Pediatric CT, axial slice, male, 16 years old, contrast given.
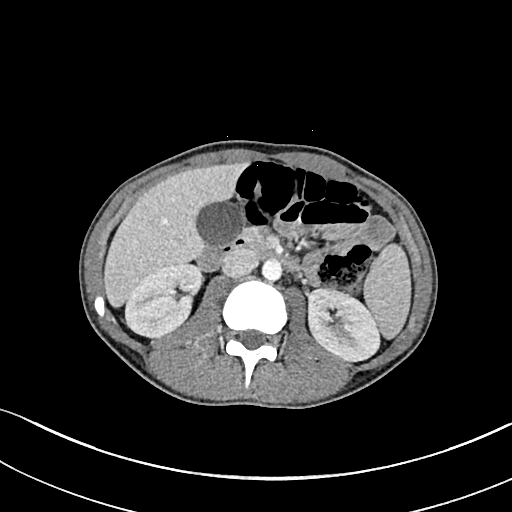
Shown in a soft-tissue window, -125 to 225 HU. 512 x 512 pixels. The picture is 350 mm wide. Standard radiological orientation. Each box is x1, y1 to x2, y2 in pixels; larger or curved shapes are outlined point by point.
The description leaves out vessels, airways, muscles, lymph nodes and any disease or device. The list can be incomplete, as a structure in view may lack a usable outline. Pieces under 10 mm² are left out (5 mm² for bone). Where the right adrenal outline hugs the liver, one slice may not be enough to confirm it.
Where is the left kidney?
Outline [318, 288, 339, 290, 362, 303, 371, 315, 379, 334, 379, 346, 373, 354, 361, 361, 347, 361, 316, 341, 308, 326, 307, 308, 310, 292].
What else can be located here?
Liver: outline [242, 162, 248, 163, 236, 177, 230, 195, 203, 203, 195, 213, 193, 228, 202, 244, 196, 255, 146, 273, 122, 304, 113, 306, 105, 290, 106, 258, 119, 226, 138, 199, 154, 185, 185, 170]
Right kidney: outline [179, 263, 193, 264, 202, 275, 199, 290, 191, 297, 188, 316, 177, 328, 159, 337, 146, 337, 134, 332, 125, 319, 125, 307, 130, 294, 139, 281, 150, 272]
Gallbladder: x1=195 y1=200 x2=245 y2=247
Duodenum: outline [239, 237, 252, 241, 262, 240, 275, 252, 287, 257, 299, 256, 302, 263, 301, 269, 298, 271, 287, 271, 283, 269, 276, 257, 270, 256, 261, 260, 252, 249, 246, 246, 237, 247, 227, 252, 222, 257, 219, 267, 214, 271, 204, 271, 197, 265, 196, 258, 205, 246, 211, 248, 222, 248, 231, 244]
Large bowel: outline [257, 159, 299, 166, 331, 178, 352, 182, 371, 205, 364, 207, 356, 202, 339, 203, 325, 198, 315, 201, 295, 199, 266, 226, 251, 225, 240, 207, 234, 186, 244, 169]; x1=316 y1=243 x2=374 y2=296
Vertebral canal: x1=239 y1=328 x2=264 y2=348
Pancreas: x1=241 y1=227 x2=262 y2=239
Small bowel: outline [296, 200, 307, 203, 321, 200, 335, 204, 355, 203, 370, 208, 372, 215, 384, 216, 395, 228, 396, 234, 377, 250, 366, 242, 356, 242, 343, 252, 326, 251, 315, 268, 319, 285, 312, 286, 303, 272, 303, 258, 309, 252, 331, 246, 334, 242, 313, 238, 287, 239, 278, 235, 273, 227, 274, 220]
Spleen: outline [390, 243, 397, 244, 407, 259, 410, 273, 410, 303, 402, 326, 389, 338, 383, 334, 366, 303, 364, 284, 376, 257]
Bone: x1=95 y1=297 x2=104 y2=315; outline [252, 280, 270, 285, 283, 298, 286, 312, 285, 323, 273, 334, 255, 328, 235, 330, 229, 327, 224, 319, 224, 305, 230, 293, 240, 284]; outline [230, 340, 239, 342, 248, 350, 255, 350, 263, 345, 270, 345, 275, 348, 276, 356, 273, 360, 269, 360, 265, 357, 260, 358, 254, 365, 249, 383, 246, 385, 245, 365, 242, 358, 239, 355, 231, 355, 226, 351, 226, 345]
Body surface (skin): outline [226, 140, 299, 144, 338, 154, 394, 188, 419, 218, 429, 239, 437, 271, 433, 313, 422, 339, 412, 352, 366, 387, 327, 403, 296, 409, 192, 403, 162, 391, 140, 376, 92, 327, 82, 302, 79, 261, 86, 233, 101, 206, 122, 183, 139, 172, 186, 150]